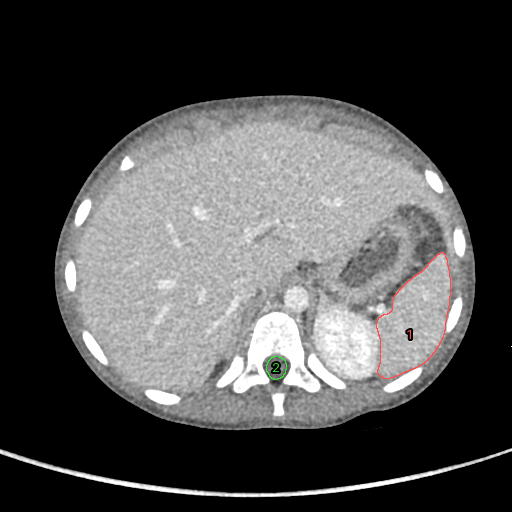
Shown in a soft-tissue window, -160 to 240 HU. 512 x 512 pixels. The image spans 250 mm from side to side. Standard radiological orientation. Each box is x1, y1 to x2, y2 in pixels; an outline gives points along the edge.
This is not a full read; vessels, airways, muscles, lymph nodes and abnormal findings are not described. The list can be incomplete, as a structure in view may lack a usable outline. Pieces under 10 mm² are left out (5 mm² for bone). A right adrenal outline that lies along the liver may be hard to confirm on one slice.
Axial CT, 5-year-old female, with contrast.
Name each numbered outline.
1: spleen
2: spinal canal
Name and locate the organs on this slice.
Spinal canal: x1=266 y1=356 x2=286 y2=379
Liver: outline [258, 122, 281, 122, 311, 130, 383, 156, 416, 173, 445, 208, 459, 273, 455, 275, 450, 268, 444, 232, 437, 219, 419, 205, 398, 205, 343, 255, 304, 261, 273, 286, 261, 285, 255, 274, 233, 280, 229, 291, 242, 308, 235, 315, 218, 361, 202, 385, 195, 389, 172, 390, 132, 383, 112, 364, 90, 329, 82, 309, 77, 255, 84, 232, 109, 192, 136, 168, 199, 144, 230, 128]
Spleen: outline [440, 252, 447, 259, 450, 277, 449, 306, 443, 337, 424, 363, 394, 377, 383, 378, 377, 373, 380, 362, 377, 319, 392, 309, 392, 299, 398, 290]
Stomach: outline [391, 214, 406, 219, 413, 231, 413, 256, 404, 275, 387, 290, 364, 301, 350, 302, 335, 296, 320, 281, 317, 267, 354, 251]
Right adrenal gland: x1=226 y1=315 x2=243 y2=359
Left adrenal gland: x1=319 y1=293 x2=332 y2=304
Left kidney: outline [331, 305, 341, 305, 359, 313, 373, 326, 378, 340, 378, 361, 371, 376, 360, 380, 347, 379, 329, 370, 321, 361, 313, 339, 313, 328, 319, 311]
Bones: x1=65 y1=261 x2=76 y2=290; x1=75 y1=199 x2=91 y2=225; x1=83 y1=331 x2=107 y2=364; x1=121 y1=157 x2=133 y2=170; x1=145 y1=389 x2=179 y2=404; outline [272, 312, 284, 313, 295, 322, 303, 350, 303, 365, 317, 380, 319, 388, 316, 391, 308, 391, 301, 386, 284, 383, 291, 364, 287, 357, 275, 351, 266, 356, 262, 362, 262, 368, 268, 378, 267, 383, 251, 385, 242, 392, 234, 390, 234, 379, 219, 387, 218, 381, 236, 356, 243, 362, 241, 372, 246, 370, 248, 350, 256, 322]; x1=272 y1=393 x2=283 y2=415; outline [311, 354, 314, 354, 321, 364, 331, 374, 342, 381, 345, 386, 343, 388, 335, 388, 318, 376, 308, 365, 308, 358]; x1=384 y1=368 x2=421 y2=392; x1=425 y1=170 x2=443 y2=192; x1=446 y1=298 x2=462 y2=331; x1=453 y1=229 x2=465 y2=256
Skin surface: outline [257, 95, 326, 97, 376, 114, 405, 134, 432, 160, 459, 202, 469, 230, 475, 265, 475, 290, 469, 323, 441, 373, 419, 394, 400, 405, 316, 429, 221, 431, 176, 423, 144, 411, 109, 388, 85, 362, 66, 329, 55, 290, 56, 249, 66, 216, 99, 161, 129, 132, 164, 112, 197, 102]